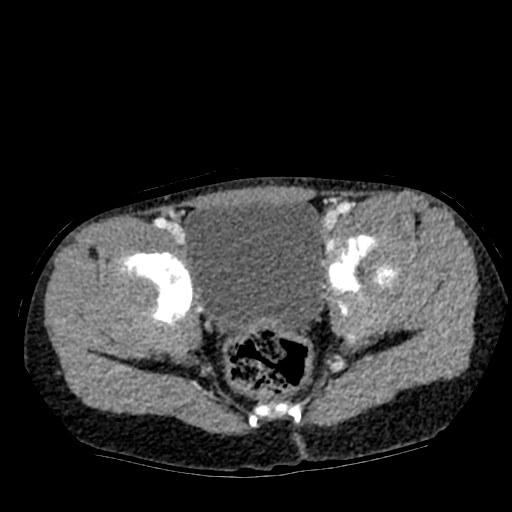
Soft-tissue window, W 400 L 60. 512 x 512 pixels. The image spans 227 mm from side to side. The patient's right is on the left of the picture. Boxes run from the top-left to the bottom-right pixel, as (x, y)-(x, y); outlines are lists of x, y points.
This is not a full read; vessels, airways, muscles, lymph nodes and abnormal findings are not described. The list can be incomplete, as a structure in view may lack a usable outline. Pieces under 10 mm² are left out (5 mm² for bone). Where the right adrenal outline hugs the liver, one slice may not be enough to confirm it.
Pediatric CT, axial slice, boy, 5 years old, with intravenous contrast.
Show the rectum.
Outline (250, 328) (296, 332) (311, 342) (314, 350) (313, 367) (307, 382) (299, 391) (282, 398) (260, 398) (241, 393) (228, 383) (222, 358) (223, 341) (234, 330); area 10.9 cm².
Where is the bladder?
Outline (293, 201) (311, 204) (318, 215) (322, 286) (319, 314) (306, 325) (288, 329) (257, 325) (230, 328) (215, 322) (204, 309) (195, 287) (187, 253) (187, 214) (199, 208); area 30.4 cm².
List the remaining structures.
- Head of the left femur: (369, 263)-(401, 290); area 1.4 cm²
- Remaining bones: outline (153, 253) (168, 253) (183, 265) (189, 276) (191, 285) (189, 307) (183, 315) (171, 322) (162, 321) (154, 316) (159, 296) (157, 285) (149, 278) (139, 275) (133, 269) (128, 268) (125, 263) (129, 257) (135, 254); (250, 416)-(255, 423); (257, 406)-(268, 414); (277, 404)-(299, 419); outline (359, 236) (370, 237) (373, 240) (373, 243) (355, 265) (353, 275) (358, 284) (358, 288) (354, 291) (342, 291) (333, 286) (330, 280) (329, 269) (330, 266) (337, 261) (348, 248) (349, 240)
- Body surface (skin): outline (260, 175) (347, 178) (400, 184) (440, 198) (465, 218) (489, 251) (507, 294) (507, 305) (495, 343) (472, 390) (450, 420) (429, 438) (356, 459) (268, 470) (208, 471) (111, 453) (84, 442) (44, 398) (24, 356) (28, 304) (49, 255) (70, 230) (105, 210) (201, 184)